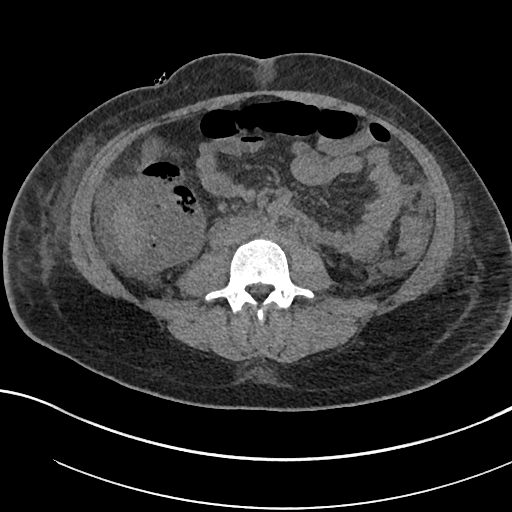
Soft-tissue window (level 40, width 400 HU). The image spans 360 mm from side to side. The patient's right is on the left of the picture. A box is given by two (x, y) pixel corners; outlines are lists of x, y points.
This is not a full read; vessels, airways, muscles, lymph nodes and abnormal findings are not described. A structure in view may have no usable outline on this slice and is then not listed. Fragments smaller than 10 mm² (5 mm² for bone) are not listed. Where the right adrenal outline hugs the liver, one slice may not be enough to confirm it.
Pediatric CT, axial slice, 15-year-old female.
Outlined structures:
| Organ or tissue | Where |
|---|---|
| Liver | outline (121, 200) (133, 208) (140, 225) (143, 251) (140, 257) (134, 261) (130, 259) (120, 247) (114, 228) (114, 207); about 6.4 cm² on this slice |
| Small intestine | outline (276, 99) (342, 109) (354, 114) (359, 124) (352, 134) (339, 138) (268, 134) (267, 147) (246, 157) (218, 151) (216, 167) (229, 173) (235, 183) (254, 188) (256, 197) (248, 203) (243, 198) (220, 199) (210, 195) (194, 165) (198, 143) (203, 138) (199, 131) (200, 116) (210, 109) (233, 109); outline (294, 141) (303, 142) (317, 153) (334, 158) (354, 156) (375, 144) (391, 148) (391, 166) (403, 183) (403, 202) (378, 254) (371, 261) (361, 261) (331, 245) (304, 236) (289, 217) (275, 219) (268, 215) (266, 206) (276, 197) (276, 188) (286, 187) (294, 194) (293, 204) (325, 230) (351, 230) (359, 226) (366, 202) (378, 195) (367, 165) (355, 173) (338, 173) (332, 181) (320, 186) (299, 181) (290, 171) (290, 162) (296, 155) (291, 148); about 74.6 cm² on this slice |
| Large intestine | outline (154, 134) (184, 152) (195, 193) (206, 213) (207, 231) (197, 257) (156, 273) (144, 273) (138, 269) (144, 255) (142, 225) (129, 200) (129, 188) (139, 167) (144, 144); outline (367, 121) (376, 121) (383, 125) (391, 133) (391, 141) (389, 143) (373, 143) (347, 156) (337, 156) (325, 153) (321, 151) (315, 144) (316, 140) (319, 138) (332, 140) (348, 138) (354, 135) (361, 125); outline (405, 212) (414, 213) (419, 218) (423, 229) (423, 240) (420, 246) (414, 251) (402, 251) (399, 249) (399, 223) (402, 215); about 48.9 cm² on this slice |
| Skeleton | outline (260, 239) (272, 242) (280, 248) (285, 256) (290, 281) (294, 286) (309, 290) (313, 295) (309, 297) (297, 293) (286, 307) (280, 307) (274, 301) (265, 304) (265, 300) (275, 287) (270, 283) (257, 281) (244, 287) (255, 303) (246, 301) (238, 310) (233, 310) (228, 298) (224, 295) (207, 299) (208, 294) (223, 290) (228, 285) (230, 268) (236, 251) (241, 246); (258, 310)-(262, 319) |
| Outer skin contour | outline (226, 52) (256, 58) (311, 52) (346, 60) (394, 84) (420, 104) (453, 139) (483, 181) (510, 229) (511, 237) (510, 326) (476, 361) (430, 387) (361, 405) (313, 411) (209, 409) (129, 389) (45, 347) (24, 332) (14, 318) (1, 284) (1, 234) (16, 195) (34, 165) (71, 126) (107, 100) (135, 88) (161, 86) (185, 64) (203, 56) |